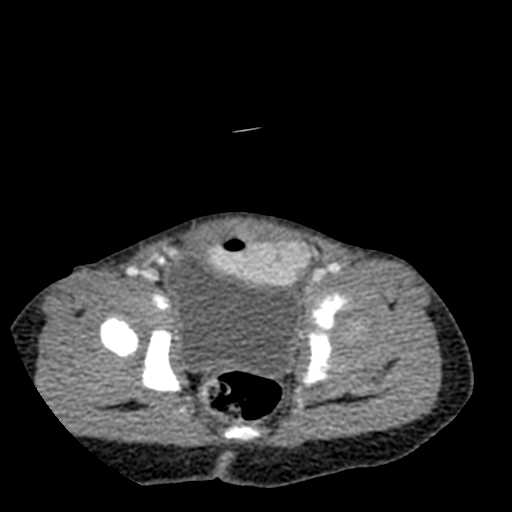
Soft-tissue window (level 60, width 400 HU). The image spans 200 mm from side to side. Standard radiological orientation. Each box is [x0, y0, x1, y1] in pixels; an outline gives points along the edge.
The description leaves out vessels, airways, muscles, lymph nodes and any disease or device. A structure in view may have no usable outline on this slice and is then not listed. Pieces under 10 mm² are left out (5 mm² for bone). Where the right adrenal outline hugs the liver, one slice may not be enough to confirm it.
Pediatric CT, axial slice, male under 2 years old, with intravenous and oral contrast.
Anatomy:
Right femoral head at outline 113,318 119,321 124,321 129,329 136,335 136,348 130,353 125,355 119,355 115,351 106,347 102,340 100,328 104,323; 1.5 cm². The large intestine is at [154, 248, 179, 265]. Urinary bladder: outline 186,252 190,252 205,270 228,280 257,288 277,289 293,285 297,288 300,306 295,348 288,371 242,361 229,361 194,373 187,371 176,299 165,280 168,266; 16.7 cm². The rectum is at outline 228,365 265,372 282,381 286,391 285,402 273,421 263,425 237,426 221,422 207,413 198,398 200,385 211,371; 6.6 cm². Small intestine: outline 235,229 244,230 272,242 291,243 303,239 310,249 309,268 298,281 278,287 248,284 208,269 202,262 202,253; 6.9 cm². The other bones are at outline 156,330 163,330 170,335 168,362 178,382 179,388 176,390 157,390 150,388 143,383 142,374 145,368 145,359 152,333; [154, 295, 167, 309]; [225, 427, 257, 438]; outline 312,333 325,334 327,336 330,346 330,351 326,361 328,367 324,371 326,376 322,379 318,379 313,382 307,383 304,381 304,379 307,375 308,367 311,361 310,357 312,353 310,345 310,334; [313, 294, 345, 329]. Skin surface: outline 225,211 252,211 288,218 340,240 391,254 412,266 450,310 471,356 471,389 451,420 424,444 394,461 276,487 250,487 216,481 145,483 121,473 85,446 54,413 34,383 16,342 15,325 19,314 41,290 68,272 185,220.